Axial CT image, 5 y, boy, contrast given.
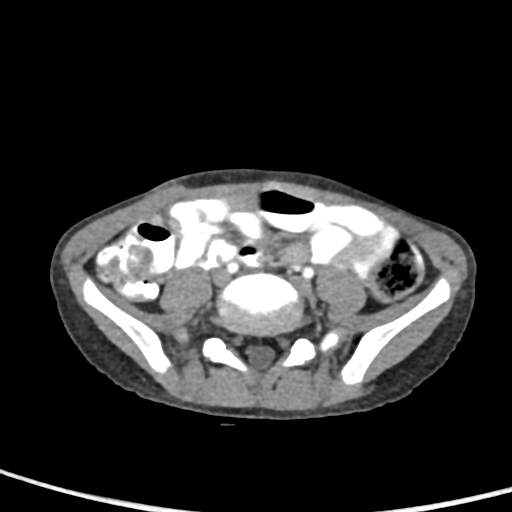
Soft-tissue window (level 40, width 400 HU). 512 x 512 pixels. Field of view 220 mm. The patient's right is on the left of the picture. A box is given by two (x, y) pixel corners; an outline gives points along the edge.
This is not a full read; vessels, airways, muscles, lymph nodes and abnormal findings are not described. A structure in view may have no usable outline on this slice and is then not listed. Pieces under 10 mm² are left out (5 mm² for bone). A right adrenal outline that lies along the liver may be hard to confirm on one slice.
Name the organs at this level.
Small intestine and large intestine.
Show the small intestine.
Outline (267, 187) (285, 188) (326, 204) (364, 207) (394, 226) (399, 234) (389, 252) (371, 268) (366, 283) (332, 264) (290, 263) (272, 268) (251, 268) (231, 259) (211, 270) (174, 266) (180, 235) (179, 222) (169, 215) (174, 202); 27.5 cm².
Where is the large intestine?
Outline (149, 214) (174, 220) (178, 225) (178, 235) (173, 265) (161, 277) (158, 295) (148, 302) (136, 302) (119, 295) (113, 283) (101, 281) (96, 275) (95, 261) (101, 249) (137, 220); outline (399, 236) (409, 239) (419, 250) (424, 266) (423, 278) (417, 288) (407, 295) (395, 301) (382, 302) (376, 299) (370, 291) (370, 275) (373, 268) (391, 252); 14.0 cm².
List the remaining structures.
- Bones: outline (87, 280) (90, 280) (99, 292) (112, 304) (141, 322) (157, 336) (161, 350) (169, 362) (169, 365) (163, 372) (157, 371) (150, 365) (137, 344) (119, 325) (85, 300) (83, 290); outline (211, 338) (217, 338) (221, 340) (225, 348) (244, 365) (245, 370) (238, 369) (223, 362) (213, 361) (208, 356) (206, 356) (203, 352) (204, 344) (207, 340); outline (260, 273) (276, 276) (287, 282) (296, 292) (297, 297) (295, 301) (291, 301) (265, 314) (261, 312) (253, 314) (242, 309) (235, 303) (226, 300) (222, 296) (227, 286) (234, 280) (242, 276); outline (299, 339) (306, 339) (313, 346) (314, 355) (311, 358) (305, 360) (301, 364) (289, 366) (284, 365) (284, 362) (291, 353) (292, 346); (322, 333)-(337, 349); outline (441, 279) (444, 279) (449, 286) (448, 298) (410, 322) (391, 337) (372, 359) (360, 381) (346, 383) (342, 376) (342, 370) (353, 356) (362, 338) (374, 328) (392, 322) (409, 312) (430, 293)
- Skin surface: outline (230, 168) (324, 176) (457, 233) (473, 255) (475, 298) (463, 335) (443, 365) (409, 394) (392, 403) (356, 413) (305, 419) (226, 418) (189, 411) (136, 395) (97, 370) (70, 338) (54, 300) (50, 268) (58, 242) (82, 219) (158, 184) (194, 172)